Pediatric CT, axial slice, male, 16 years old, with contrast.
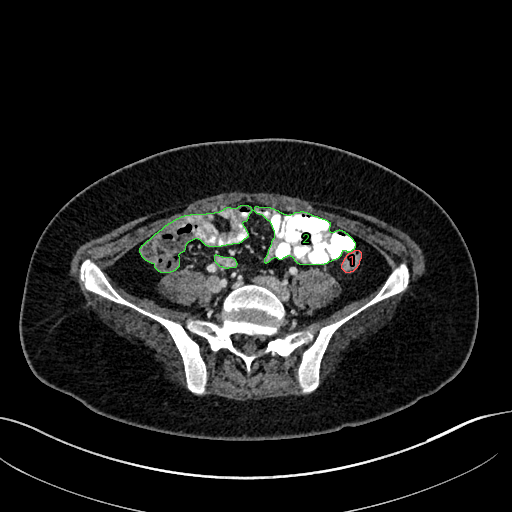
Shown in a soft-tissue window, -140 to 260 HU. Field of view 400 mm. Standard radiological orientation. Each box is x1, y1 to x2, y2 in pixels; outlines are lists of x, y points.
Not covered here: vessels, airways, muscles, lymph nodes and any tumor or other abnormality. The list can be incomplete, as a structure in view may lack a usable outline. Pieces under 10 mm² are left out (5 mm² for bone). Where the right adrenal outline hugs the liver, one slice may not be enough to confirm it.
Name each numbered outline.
1: large bowel
2: small bowel
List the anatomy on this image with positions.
- Small bowel: outline [240, 205, 248, 205, 253, 210, 255, 206, 270, 207, 287, 215, 307, 212, 330, 222, 331, 232, 339, 229, 347, 233, 355, 247, 348, 252, 343, 250, 338, 258, 324, 264, 299, 264, 289, 255, 282, 259, 274, 257, 265, 263, 274, 231, 268, 220, 252, 210, 242, 223, 248, 236, 241, 242, 208, 246, 195, 238, 178, 255, 179, 266, 173, 271, 158, 271, 139, 252, 141, 245, 181, 216, 213, 213]; x1=214 y1=254 x2=237 y2=268
- Large bowel: x1=341 y1=250 x2=361 y2=272
- Bone: outline [86, 260, 89, 260, 99, 269, 121, 298, 145, 312, 179, 324, 183, 328, 188, 337, 199, 348, 199, 355, 205, 366, 205, 382, 202, 392, 195, 392, 189, 388, 182, 356, 171, 334, 163, 324, 134, 307, 114, 301, 85, 286, 85, 279, 81, 278, 81, 266]; outline [225, 320, 269, 326, 276, 329, 273, 333, 270, 334, 234, 332, 229, 335, 231, 344, 237, 352, 248, 357, 254, 357, 249, 364, 249, 370, 246, 362, 241, 356, 226, 347, 221, 347, 217, 350, 213, 350, 209, 341, 204, 336, 188, 327, 191, 322, 199, 321, 208, 322, 221, 328, 224, 325]; outline [244, 286, 259, 286, 270, 291, 278, 299, 283, 308, 283, 315, 281, 318, 278, 319, 276, 316, 271, 315, 265, 310, 256, 307, 239, 307, 236, 310, 232, 308, 230, 311, 226, 311, 224, 309, 224, 303, 226, 299, 233, 291]; outline [301, 332, 307, 332, 311, 339, 306, 343, 304, 342, 295, 347, 287, 355, 280, 355, 277, 352, 272, 352, 270, 350, 266, 351, 268, 344, 271, 341, 277, 339, 285, 339, 288, 336]; outline [402, 265, 405, 266, 408, 273, 406, 286, 399, 292, 363, 308, 342, 323, 332, 333, 319, 363, 317, 385, 310, 391, 304, 391, 298, 371, 302, 363, 303, 354, 313, 345, 320, 330, 338, 322, 366, 305, 379, 293, 394, 271]
- Body surface (skin): outline [257, 138, 304, 140, 362, 156, 402, 176, 445, 211, 469, 251, 479, 297, 475, 339, 461, 370, 434, 393, 384, 419, 325, 435, 280, 441, 209, 441, 132, 427, 95, 413, 72, 396, 41, 381, 30, 368, 22, 349, 20, 310, 34, 249, 58, 211, 91, 184, 153, 154, 190, 144]